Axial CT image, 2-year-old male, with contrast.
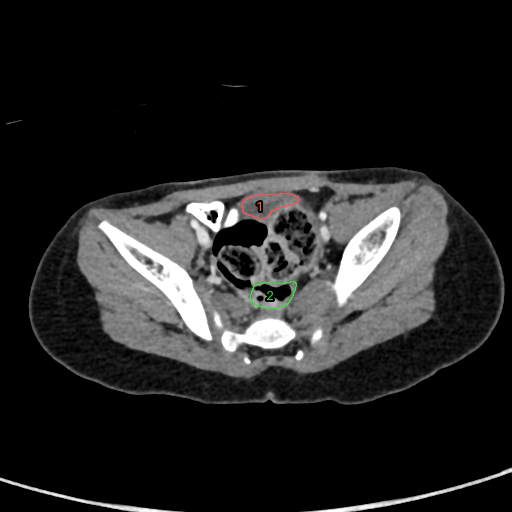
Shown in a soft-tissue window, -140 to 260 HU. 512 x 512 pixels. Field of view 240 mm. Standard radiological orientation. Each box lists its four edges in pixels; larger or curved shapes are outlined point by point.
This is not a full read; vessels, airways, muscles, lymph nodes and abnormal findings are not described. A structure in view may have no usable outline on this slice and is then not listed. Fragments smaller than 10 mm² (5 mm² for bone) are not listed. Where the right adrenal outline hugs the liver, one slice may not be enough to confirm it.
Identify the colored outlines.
1: urinary bladder
2: rectum
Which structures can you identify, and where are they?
- Small intestine: outline (215, 200) (221, 200) (229, 208) (233, 205) (236, 205) (239, 208) (240, 217) (235, 222) (229, 225) (219, 227) (215, 231) (211, 231) (194, 215) (185, 211) (184, 209) (188, 203) (193, 201) (211, 203)
- Large intestine: outline (297, 204) (307, 206) (315, 216) (320, 235) (320, 256) (309, 271) (294, 279) (254, 283) (249, 298) (244, 299) (216, 269) (211, 252) (214, 235) (245, 216) (265, 220) (275, 210)
- Urinary bladder: outline (280, 193) (293, 194) (298, 196) (299, 200) (294, 204) (275, 209) (266, 218) (254, 217) (244, 213) (242, 210) (242, 202) (249, 197) (262, 194)
- Rectum: outline (290, 281) (294, 281) (296, 283) (295, 290) (289, 302) (282, 307) (265, 308) (254, 304) (250, 299) (252, 288) (256, 284) (263, 282) (285, 283)
- Skeleton: outline (103, 222) (169, 259) (187, 273) (203, 308) (210, 333) (208, 339) (190, 329) (169, 298) (128, 263) (102, 229); outline (269, 318) (283, 322) (293, 331) (293, 336) (287, 342) (277, 347) (263, 347) (243, 341) (232, 350) (228, 350) (224, 346) (222, 342) (222, 336) (225, 332) (243, 334) (255, 322); outline (390, 208) (395, 208) (399, 212) (399, 224) (393, 241) (365, 279) (343, 302) (340, 302) (334, 285) (346, 247) (361, 229)
- Outer skin contour: outline (372, 166) (413, 170) (444, 188) (481, 225) (503, 271) (505, 299) (492, 331) (474, 351) (426, 379) (363, 403) (232, 402) (220, 405) (170, 395) (138, 395) (111, 389) (67, 369) (38, 341) (28, 311) (34, 275) (56, 233) (89, 202) (166, 182) (195, 181) (262, 170) (336, 171)